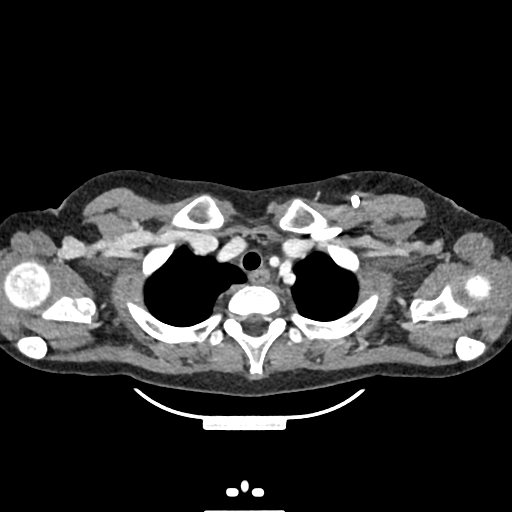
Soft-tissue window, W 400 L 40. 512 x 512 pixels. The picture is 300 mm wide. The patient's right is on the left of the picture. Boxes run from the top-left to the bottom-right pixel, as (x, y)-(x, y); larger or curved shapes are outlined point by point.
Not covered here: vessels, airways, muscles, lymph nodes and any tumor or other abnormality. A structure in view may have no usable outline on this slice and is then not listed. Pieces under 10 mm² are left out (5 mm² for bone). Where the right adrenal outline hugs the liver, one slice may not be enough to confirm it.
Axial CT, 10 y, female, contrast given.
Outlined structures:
The right lung is at outline (181, 246) (185, 246) (196, 256) (212, 257) (219, 263) (232, 264) (245, 275) (243, 282) (231, 284) (218, 295) (205, 319) (184, 326) (171, 325) (155, 317) (146, 305) (144, 295) (148, 279). Vertebral canal: (243, 313)-(267, 336). The esophagus is at (249, 269)-(270, 284). The left lung is at outline (316, 252) (324, 254) (337, 267) (351, 273) (357, 285) (355, 300) (350, 308) (342, 315) (325, 321) (303, 315) (298, 310) (292, 294) (297, 277) (294, 271) (296, 265). Bone: (5, 263)-(49, 307); (18, 336)-(46, 358); (42, 297)-(95, 323); outline (128, 303) (141, 308) (158, 321) (177, 328) (194, 326) (217, 315) (220, 318) (216, 325) (201, 341) (194, 340) (168, 343) (153, 337) (145, 331) (132, 316) (128, 307); outline (170, 244) (173, 244) (173, 249) (168, 257) (154, 270) (148, 274) (145, 274) (142, 266) (146, 256) (153, 250) (157, 248) (165, 248); (173, 196)-(223, 229); (210, 331)-(221, 344); outline (230, 318) (234, 319) (240, 325) (241, 331) (244, 334) (253, 338) (258, 338) (264, 335) (268, 331) (270, 324) (275, 319) (281, 318) (285, 322) (283, 330) (270, 344) (265, 353) (261, 365) (261, 373) (252, 373) (250, 371) (251, 365) (248, 355) (240, 344) (226, 331) (224, 323); (229, 286)-(279, 315); outline (294, 200) (300, 200) (315, 210) (324, 218) (327, 227) (338, 227) (341, 229) (340, 232) (332, 238) (320, 241) (314, 239) (308, 232) (296, 232) (282, 228) (280, 226) (280, 220) (287, 213); (290, 329)-(301, 341); outline (373, 295) (377, 296) (377, 301) (369, 316) (357, 328) (340, 338) (310, 338) (292, 319) (293, 315) (297, 314) (317, 322) (331, 322) (352, 312); (327, 245)-(358, 270); outline (447, 286) (450, 289) (452, 299) (458, 305) (467, 310) (465, 316) (452, 317) (441, 320) (419, 319) (415, 322) (413, 320) (412, 311) (410, 308) (412, 302) (416, 299) (422, 301) (434, 300) (441, 294); (456, 336)-(484, 359); (466, 276)-(489, 297). Body surface (skin): outline (116, 170) (141, 170) (186, 181) (202, 180) (237, 188) (307, 183) (358, 170) (381, 170) (418, 180) (465, 209) (510, 228) (510, 345) (488, 361) (447, 377) (369, 377) (352, 383) (261, 397) (155, 387) (123, 374) (78, 375) (31, 367) (0, 348) (1, 219) (25, 210) (55, 206) (91, 178).